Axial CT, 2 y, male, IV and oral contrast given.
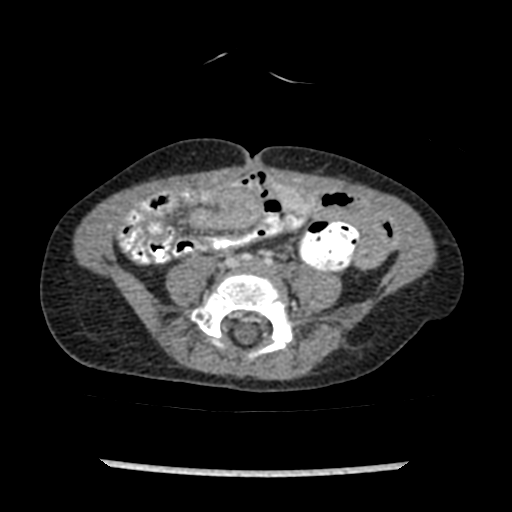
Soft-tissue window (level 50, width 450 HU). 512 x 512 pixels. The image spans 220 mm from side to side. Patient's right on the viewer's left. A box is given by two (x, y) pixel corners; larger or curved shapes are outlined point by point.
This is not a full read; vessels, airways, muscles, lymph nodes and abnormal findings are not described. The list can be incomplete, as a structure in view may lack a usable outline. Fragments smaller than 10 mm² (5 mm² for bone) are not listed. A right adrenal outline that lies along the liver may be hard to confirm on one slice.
Anatomy:
Small intestine: outline (259, 169) (266, 169) (289, 183) (338, 186) (371, 198) (396, 219) (400, 230) (396, 247) (376, 265) (356, 265) (354, 261) (362, 245) (360, 226) (332, 216) (310, 217) (298, 228) (285, 233) (192, 251) (158, 263) (137, 263) (120, 247) (118, 224) (128, 208) (146, 194) (181, 187) (219, 185)
Large intestine: outline (319, 219) (343, 221) (352, 225) (358, 231) (359, 240) (357, 247) (350, 261) (343, 269) (337, 271) (317, 269) (306, 263) (300, 255) (299, 245) (302, 233) (310, 222)
Bones: outline (242, 274) (266, 279) (277, 292) (278, 296) (274, 300) (284, 305) (283, 310) (291, 331) (291, 339) (283, 348) (250, 356) (274, 341) (271, 321) (255, 310) (235, 309) (226, 314) (220, 321) (221, 335) (217, 345) (212, 343) (211, 336) (192, 319) (192, 313) (205, 306) (226, 278)
Skin surface: outline (200, 138) (224, 140) (249, 149) (299, 146) (322, 150) (356, 161) (404, 185) (439, 215) (457, 244) (463, 265) (463, 283) (456, 304) (372, 371) (342, 383) (310, 390) (245, 392) (111, 373) (77, 361) (52, 335) (41, 304) (42, 263) (56, 225) (78, 201) (135, 161) (169, 144)